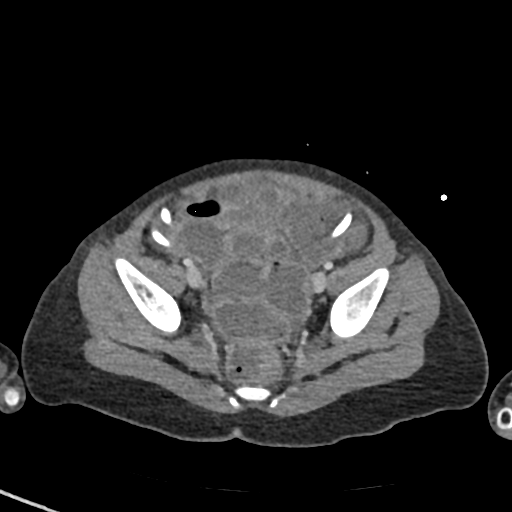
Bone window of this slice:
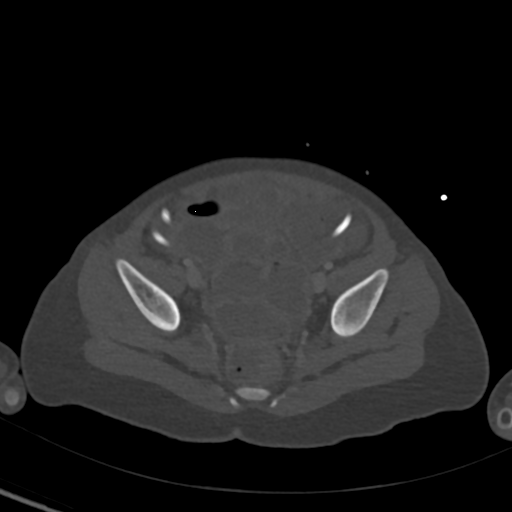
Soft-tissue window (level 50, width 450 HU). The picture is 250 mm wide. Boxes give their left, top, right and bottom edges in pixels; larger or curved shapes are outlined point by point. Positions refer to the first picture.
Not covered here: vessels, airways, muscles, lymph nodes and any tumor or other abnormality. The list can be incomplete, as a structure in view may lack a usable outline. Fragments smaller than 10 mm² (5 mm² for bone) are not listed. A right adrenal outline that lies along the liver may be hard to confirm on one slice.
Transverse CT slice, male aged 3, with contrast.
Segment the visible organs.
Large intestine: outline (251, 180) (272, 182) (285, 189) (321, 192) (355, 208) (367, 225) (365, 241) (360, 248) (327, 260) (310, 274) (307, 307) (292, 321) (289, 336) (281, 342) (225, 338) (212, 318) (210, 272) (197, 260) (173, 252) (167, 238) (167, 229) (181, 202) with a hole (233, 201) (248, 201) (264, 207) (273, 218) (270, 228) (259, 232) (225, 225) (220, 219) (220, 212)
Urinary bladder: outline (232, 203) (248, 203) (262, 208) (269, 214) (271, 218) (270, 225) (267, 229) (263, 231) (248, 227) (228, 225) (222, 220) (222, 210) (227, 205)
Rectum: outline (243, 341) (268, 344) (278, 350) (282, 361) (282, 374) (278, 381) (272, 383) (240, 383) (232, 381) (229, 378) (226, 372) (228, 350) (232, 344)
Bones: left=7, top=392, right=17, bottom=403; outline (119, 259) (126, 260) (173, 299) (179, 311) (179, 324) (174, 330) (165, 331) (160, 329) (143, 315) (130, 296) (118, 273) (116, 262); left=231, top=399, right=237, bottom=405; left=238, top=388, right=267, bottom=399; outline (380, 268) (387, 271) (387, 280) (370, 318) (355, 334) (347, 337) (338, 335) (330, 323) (330, 313) (336, 299) (347, 289)
Skin surface: outline (228, 158) (285, 158) (309, 162) (354, 180) (380, 198) (433, 255) (465, 303) (481, 335) (491, 370) (498, 375) (510, 374) (510, 438) (501, 435) (479, 407) (443, 411) (405, 421) (372, 435) (315, 447) (272, 447) (231, 440) (185, 441) (70, 404) (32, 402) (1, 413) (1, 344) (12, 346) (22, 338) (42, 293) (78, 245) (103, 222) (153, 186) (185, 170)